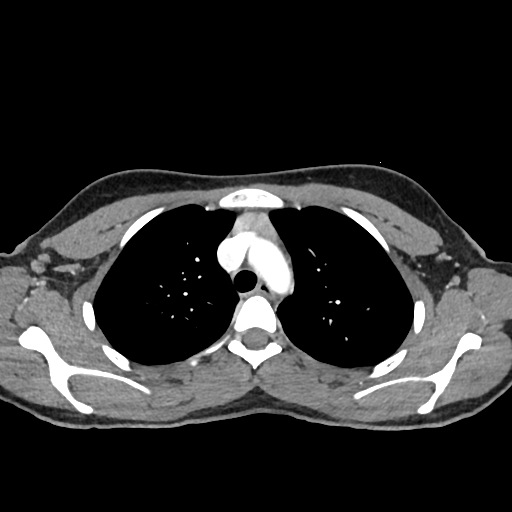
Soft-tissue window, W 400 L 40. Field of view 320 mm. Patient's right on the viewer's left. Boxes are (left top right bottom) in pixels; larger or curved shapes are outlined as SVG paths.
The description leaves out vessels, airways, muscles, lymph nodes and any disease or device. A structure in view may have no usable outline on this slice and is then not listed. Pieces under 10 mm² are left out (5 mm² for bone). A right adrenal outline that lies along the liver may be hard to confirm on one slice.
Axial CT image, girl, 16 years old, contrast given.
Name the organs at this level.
Spinal canal, right lung, left lung, thymus and esophagus.
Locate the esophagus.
Outline M261 279L274 293L273 300H270L261 294H254L251 296L247 295L256 287Z.
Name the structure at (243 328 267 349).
Spinal canal.
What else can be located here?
- Right lung: outline M183 206H199L206 212L223 210L234 217L230 229L215 250V259L226 274L227 297L235 305L231 318L214 341L183 359L167 363L135 361L121 353L99 325L94 312L96 294L132 237L157 216Z
- Left lung: outline M312 206L336 212L359 225L382 248L409 293L413 304L411 324L396 349L376 363L348 367L321 361L297 346L282 326L278 307L294 293L296 282L292 256L272 222L271 214L276 210L299 211Z
- Thymus: (232 211 277 239)
- Skeleton: outline M31 326L40 328L46 334L56 353L68 365L99 370L130 379L146 388L148 392L112 377L75 373L70 375L66 380L68 391L75 400L92 409L89 413L80 411L52 383L46 357L35 349L25 348L19 342L20 336Z; (83 302 94 329); outline M104 345H106L123 356L128 362L129 369L125 370L116 365L105 354L102 347Z; outline M160 208L162 209L157 214L140 227L121 245V241L124 234L135 221L148 212Z; (206 342 222 352); (220 188 282 206); outline M235 339H237L248 350H261L272 342H275L280 346L281 350L278 353L266 358L254 367L247 360L234 353L228 348L230 342Z; (234 296 276 332); outline M344 208L352 210L368 220L383 238L387 245V249L363 226L349 216L344 211Z; outline M467 333H473L479 336L481 338L480 346L477 349H468L458 357L449 381L443 391L436 398L432 408L429 411L420 413L418 409L429 400L436 390V384L431 380L408 379L405 381H397L375 389L359 398L354 396L358 392L372 386L392 380L414 377L426 378L438 372L451 359L461 337Z; outline M402 350L406 351L405 355L403 359L393 369L383 375L371 377L375 367L378 364Z; (414 301 424 332)
- Outer skin contour: outline M333 164L381 166L409 177L488 255L510 262L511 386L482 410L446 425L401 431L326 425L272 413L164 428L76 429L49 423L1 401V252L15 247L42 227L86 186L106 175L139 168L222 175Z